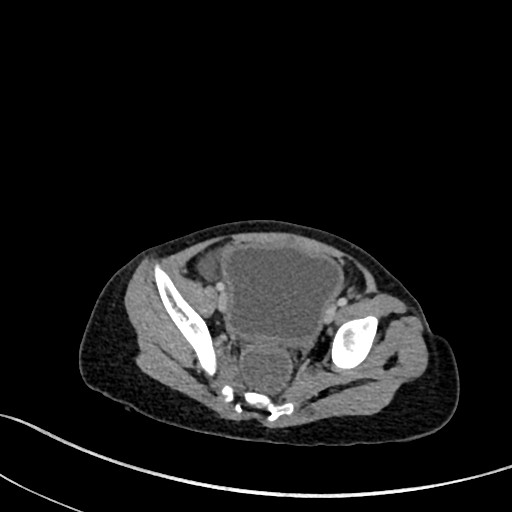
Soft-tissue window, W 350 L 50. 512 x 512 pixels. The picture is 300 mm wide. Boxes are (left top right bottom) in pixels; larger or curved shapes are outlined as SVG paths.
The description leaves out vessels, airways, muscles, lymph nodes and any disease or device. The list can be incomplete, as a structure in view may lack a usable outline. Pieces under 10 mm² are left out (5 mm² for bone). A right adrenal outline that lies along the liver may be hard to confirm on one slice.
Pediatric CT, axial slice, 3 y, male, contrast given.
On this slice:
| Structure | Location |
|---|---|
| Small intestine | outline M225 244L229 245L221 253L218 261V268L221 276L214 281H208L197 271L194 264L196 260L207 251Z |
| Urinary bladder | outline M288 239L310 252L331 258L343 270V287L326 308L319 332L306 343H286L233 333L226 325L228 290L220 266L222 255L236 244H277Z |
| Rectum | (239 343 293 396) |
| Skeleton | outline M158 271L171 282L183 300L205 323L211 339L215 358L212 371L210 372L202 366L196 351L166 309L156 282V273Z; (223 387 231 399); (246 393 267 403); (269 405 291 418); (332 316 377 367) |
| Outer skin contour | outline M243 220L284 221L335 234L363 249L397 279L419 304L430 326L446 341L455 357L459 396L453 414L441 428L419 439L382 446L291 447L237 441L180 429L144 417L103 397L85 382L79 368L80 343L96 300L111 277L135 256L153 246L210 226Z |